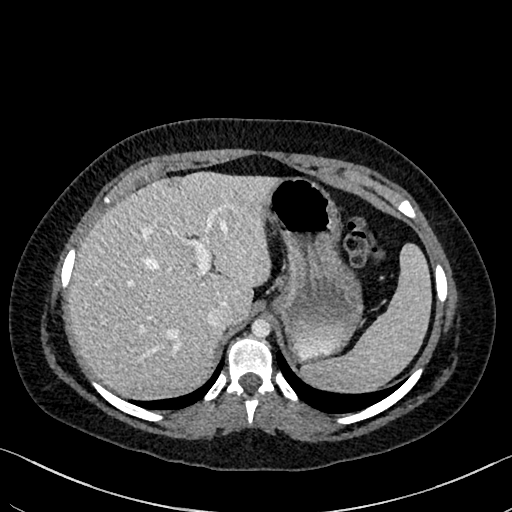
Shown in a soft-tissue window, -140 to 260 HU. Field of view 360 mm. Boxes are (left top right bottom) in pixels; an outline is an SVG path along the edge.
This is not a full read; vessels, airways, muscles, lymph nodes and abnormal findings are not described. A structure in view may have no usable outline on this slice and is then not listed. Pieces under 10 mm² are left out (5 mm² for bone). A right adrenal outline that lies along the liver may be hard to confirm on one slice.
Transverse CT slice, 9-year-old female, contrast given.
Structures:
| Organ or tissue | Where |
|---|---|
| Liver | outline M197 172L279 178L262 206L269 274L263 282L252 287L251 308L243 319L234 322L231 311L224 305L214 306L206 313L207 322L220 333L211 370L200 385L185 393L162 398L127 397L98 378L76 338L69 308V289L76 258L89 231L121 201L160 180L182 178Z |
| Right lung | outline M214 374L216 376L211 386L198 399L188 405H185L183 407H173L170 409H153L151 407H145L141 404L144 402L170 400L173 398H179L181 396H187L201 388Z |
| Vertebral canal | outline M248 373H254L261 379V383L253 393L248 392L239 384V379Z |
| Stomach | outline M286 177L315 182L333 201L339 221L341 258L354 272L363 301L359 321L345 347L333 355L304 363L290 355L284 327L270 307L282 292L288 257L280 233L264 215V205L272 190Z |
| Left lung | outline M279 354L283 357L292 372L304 384L314 390L330 392L332 394H371L373 392L388 389H391L392 391L378 401L360 409L340 411L338 413L323 411L303 399L286 380L278 364L277 356Z |
| Spleen | outline M407 243L415 244L423 254L431 298L427 327L413 357L394 377L370 390L338 391L308 382L300 373L302 366L348 353L386 312L400 280V254Z |
| Large bowel | outline M351 216H358L366 219L369 226L378 233V244L386 251L385 258L379 265H370L362 268H353L349 265L350 257L344 249L342 242L347 232L345 226L346 220Z |
| Bone | outline M71 250H73L75 254L74 263L69 280L67 284L64 286L62 284L61 272L64 260Z; outline M94 383L116 397L148 412L161 416V418L158 420H149L132 415L121 410L109 402L97 390Z; outline M221 374L225 377V382L223 386L213 398L207 400L205 396Z; outline M245 339L262 342L267 347L271 356L270 382L273 386L271 391H265L263 393L258 391L263 380L253 371H247L238 378L237 382L243 390L239 394L236 391L229 392L227 390L228 386L232 382L229 368L230 350L235 343Z; (246 400 257 422); outline M278 374L281 375L294 392L296 396L295 400L287 397L284 394L276 381V376Z; outline M420 369L421 372L415 383L406 393L390 406L378 413L357 421L349 423H341L339 421L341 418L358 414L388 397L396 391L413 373Z; (398 200 414 217); outline M437 266H440L446 278L447 292L443 300L439 298L436 287L435 271Z |
| Body surface (skin) | outline M196 118L307 120L346 126L385 142L434 183L471 236L489 277L495 304V329L487 363L474 390L453 416L426 435L394 449L318 469L220 471L167 461L105 443L60 423L34 401L18 372L8 327L14 276L34 230L68 185L106 150L143 130Z |